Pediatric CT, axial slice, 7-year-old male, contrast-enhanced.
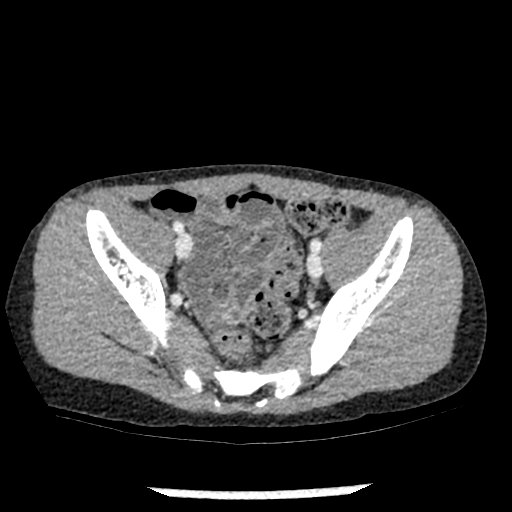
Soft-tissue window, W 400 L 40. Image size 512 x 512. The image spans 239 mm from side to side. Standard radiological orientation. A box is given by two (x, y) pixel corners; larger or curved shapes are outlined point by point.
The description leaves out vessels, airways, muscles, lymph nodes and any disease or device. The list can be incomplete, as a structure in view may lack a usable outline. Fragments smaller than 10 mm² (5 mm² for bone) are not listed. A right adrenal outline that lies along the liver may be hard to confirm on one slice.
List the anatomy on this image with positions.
Small intestine: outline (162, 188) (208, 195) (238, 193) (232, 215) (235, 222) (245, 228) (270, 223) (281, 208) (284, 216) (283, 241) (263, 257) (262, 277) (243, 303) (235, 324) (206, 332) (189, 296) (179, 288) (178, 275) (192, 257) (194, 242) (178, 218) (160, 220) (149, 213) (149, 198); 22.1 cm². Large intestine at outline (327, 196) (342, 196) (347, 200) (349, 219) (345, 225) (323, 231) (304, 242) (301, 285) (287, 303) (292, 314) (288, 329) (274, 338) (255, 333) (249, 352) (238, 363) (233, 361) (216, 346) (212, 335) (239, 322) (243, 308) (264, 278) (266, 257) (285, 243) (287, 203) (293, 199); (235, 190)-(277, 227); 18.7 cm². Rectum at (244, 354)-(257, 366). The bones are at outline (91, 209) (102, 212) (122, 243) (158, 275) (164, 295) (163, 330) (160, 334) (142, 322) (95, 258) (85, 225) (87, 213); (184, 369)-(201, 391); (214, 369)-(300, 398); (214, 401)-(219, 406); (258, 400)-(265, 405); outline (406, 216) (411, 219) (413, 228) (403, 271) (369, 313) (341, 357) (326, 371) (313, 375) (310, 371) (310, 348) (329, 301) (342, 286) (357, 279) (368, 269) (394, 226). The skin surface is at outline (212, 164) (281, 164) (312, 168) (400, 186) (433, 203) (463, 240) (483, 289) (485, 342) (470, 379) (452, 395) (428, 405) (305, 427) (143, 427) (81, 415) (53, 405) (42, 394) (24, 362) (5, 304) (10, 279) (28, 235) (59, 197) (85, 182) (134, 172).